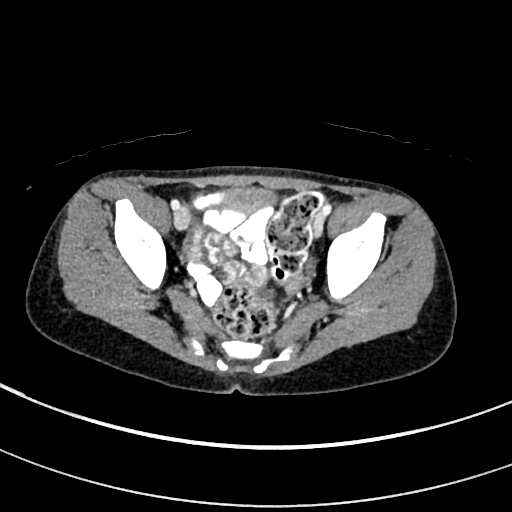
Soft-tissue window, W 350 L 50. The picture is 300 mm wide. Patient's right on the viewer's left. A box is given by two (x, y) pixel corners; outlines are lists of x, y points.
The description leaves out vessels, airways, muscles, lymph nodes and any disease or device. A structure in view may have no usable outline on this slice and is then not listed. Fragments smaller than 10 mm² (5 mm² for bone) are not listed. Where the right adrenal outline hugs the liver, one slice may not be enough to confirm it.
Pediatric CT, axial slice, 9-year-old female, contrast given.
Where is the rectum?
Outline (232, 283) (244, 283) (253, 286) (265, 300) (273, 304) (276, 324) (271, 331) (259, 337) (244, 340) (229, 336) (216, 325) (212, 319) (211, 310) (219, 300) (226, 285); area 9.5 cm².
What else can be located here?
- Gonads: (182, 230)-(192, 247); (305, 257)-(317, 274); area 1.1 cm²
- Small bowel: outline (208, 190) (223, 190) (226, 203) (239, 210) (274, 208) (264, 229) (269, 273) (267, 285) (260, 291) (244, 281) (227, 282) (210, 307) (201, 301) (186, 270) (187, 254) (194, 241) (191, 199) (197, 192); area 24.0 cm²
- Bladder: (227, 187)-(279, 209); area 3.2 cm²
- Large bowel: outline (307, 190) (321, 191) (325, 196) (325, 201) (313, 217) (311, 223) (313, 238) (301, 270) (279, 285) (273, 280) (270, 272) (266, 228) (284, 198); area 12.4 cm²
- Bone: outline (122, 199) (129, 200) (136, 214) (159, 234) (163, 243) (165, 269) (159, 285) (155, 288) (148, 287) (134, 273) (116, 244) (114, 233) (116, 202); (193, 340)-(203, 355); (217, 360)-(227, 370); (222, 341)-(261, 358); (254, 360)-(272, 372); (275, 348)-(290, 360); outline (374, 212) (385, 217) (377, 261) (367, 277) (356, 288) (341, 298) (335, 298) (330, 293) (327, 279) (327, 256) (330, 246) (338, 236) (359, 227)
- Body surface (skin): outline (217, 165) (312, 170) (386, 184) (412, 197) (439, 232) (453, 275) (457, 314) (453, 337) (444, 354) (430, 367) (411, 377) (350, 391) (302, 396) (216, 394) (175, 389) (127, 375) (72, 353) (38, 332) (26, 312) (28, 277) (52, 221) (78, 188) (94, 176) (112, 170) (178, 170)